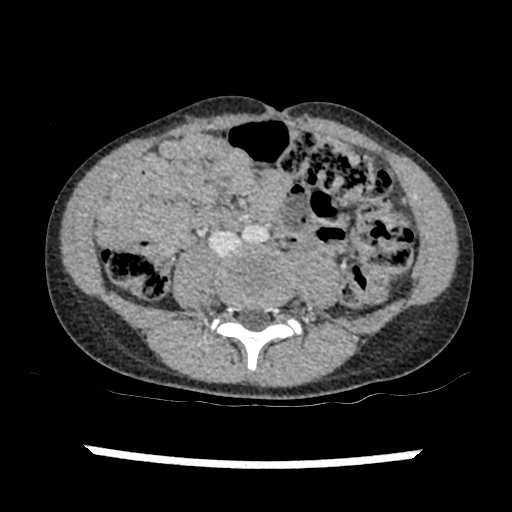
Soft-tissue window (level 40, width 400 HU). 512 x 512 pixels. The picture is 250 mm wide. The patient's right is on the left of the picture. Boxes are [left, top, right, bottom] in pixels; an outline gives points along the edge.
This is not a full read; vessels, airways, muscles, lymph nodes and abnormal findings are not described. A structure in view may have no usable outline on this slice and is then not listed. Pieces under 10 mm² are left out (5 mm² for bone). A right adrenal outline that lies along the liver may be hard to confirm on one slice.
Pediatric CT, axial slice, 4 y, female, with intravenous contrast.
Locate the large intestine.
Outline 107,245 138,250 163,266 171,275 166,294 158,300 147,301 137,298 125,289 113,284 106,276 102,266 101,254; [139, 239, 150, 247]; outline 290,124 348,142 374,157 391,173 394,185 389,200 396,210 412,218 417,240 410,270 393,286 390,297 385,301 355,309 341,303 339,292 349,256 351,214 328,191 308,187 278,170 279,159 292,145.
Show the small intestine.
Outline 274,118 286,121 289,135 289,145 275,162 276,171 308,189 328,193 349,215 347,250 342,262 312,249 284,249 276,243 270,230 258,222 247,223 240,232 215,230 207,233 183,249 171,267 148,252 153,243 149,237 140,237 134,246 98,245 96,215 106,193 117,178 149,149 180,136.
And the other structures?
Bones: [211, 319, 219, 329]; outline 291,319 299,324 300,332 297,333 295,331 291,335 283,338 277,337 267,341 258,352 256,366 253,370 247,366 247,351 244,344 236,337 224,336 217,331 218,327 222,324 232,322 239,324 251,332 260,332 271,325 288,325 288,321
Skin surface: outline 218,96 247,97 275,108 305,102 346,106 400,139 444,178 459,200 469,225 473,268 461,323 436,356 414,371 390,381 324,397 274,401 217,397 147,383 102,365 73,341 56,315 46,279 46,232 62,188 83,162 116,138 184,106